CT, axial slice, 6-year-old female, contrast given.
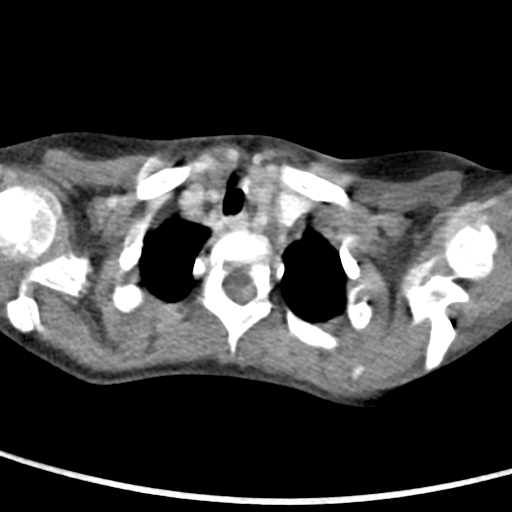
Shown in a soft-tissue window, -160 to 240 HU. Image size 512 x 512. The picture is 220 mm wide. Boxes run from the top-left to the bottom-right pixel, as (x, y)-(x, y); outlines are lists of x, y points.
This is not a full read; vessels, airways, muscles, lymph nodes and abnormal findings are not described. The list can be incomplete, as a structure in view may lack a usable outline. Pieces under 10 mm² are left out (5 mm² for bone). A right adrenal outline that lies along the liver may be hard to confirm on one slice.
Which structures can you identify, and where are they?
- Right lung: outline (171, 220) (198, 226) (207, 234) (193, 257) (191, 286) (179, 299) (162, 297) (147, 285) (142, 275) (142, 252) (146, 237)
- Spinal canal: (225, 273)-(253, 302)
- Esophagus: (226, 213)-(247, 230)
- Left lung: outline (308, 232) (318, 234) (337, 253) (343, 271) (343, 303) (338, 311) (324, 319) (308, 319) (298, 314) (284, 295) (282, 286) (286, 271) (286, 251) (295, 242) (300, 242)
- Bones: outline (13, 187) (34, 192) (44, 200) (55, 218) (55, 228) (51, 241) (43, 251) (35, 256) (17, 251) (12, 245) (1, 245) (1, 192); (8, 296)-(38, 329); (30, 257)-(87, 294); (114, 285)-(141, 311); (120, 243)-(140, 269); outline (184, 167) (189, 169) (187, 176) (180, 183) (162, 195) (150, 199) (143, 199) (138, 196) (138, 185) (150, 176) (167, 168); (194, 260)-(204, 273); outline (239, 229) (261, 236) (267, 243) (267, 250) (260, 262) (269, 270) (269, 289) (264, 298) (269, 309) (232, 345) (227, 328) (205, 305) (204, 296) (212, 266) (210, 258) (215, 245) (223, 236) with a hole (225, 260) (249, 261) (253, 265) (251, 274) (258, 295) (248, 304) (238, 305) (223, 293) (222, 264); outline (285, 168) (292, 168) (308, 172) (338, 186) (343, 191) (346, 197) (346, 203) (342, 205) (333, 201) (312, 199) (291, 188) (285, 183) (282, 178) (282, 173); outline (290, 315) (326, 333) (334, 340) (334, 344) (331, 347) (324, 347) (319, 345) (312, 345) (303, 341) (291, 331) (288, 323) (288, 317); (340, 248)-(359, 277); (349, 302)-(370, 327); outline (435, 276) (449, 277) (466, 294) (467, 298) (464, 301) (452, 302) (445, 308) (445, 315) (451, 324) (454, 335) (439, 362) (430, 367) (427, 364) (427, 356) (432, 324) (428, 318) (415, 319) (408, 293) (411, 290) (420, 288); (446, 225)-(495, 277)
- Skin surface: outline (66, 131) (97, 131) (150, 138) (254, 133) (284, 138) (335, 156) (435, 150) (489, 166) (510, 165) (510, 330) (420, 387) (372, 408) (339, 405) (285, 387) (227, 377) (168, 376) (109, 385) (71, 377) (1, 337) (0, 332) (1, 145)